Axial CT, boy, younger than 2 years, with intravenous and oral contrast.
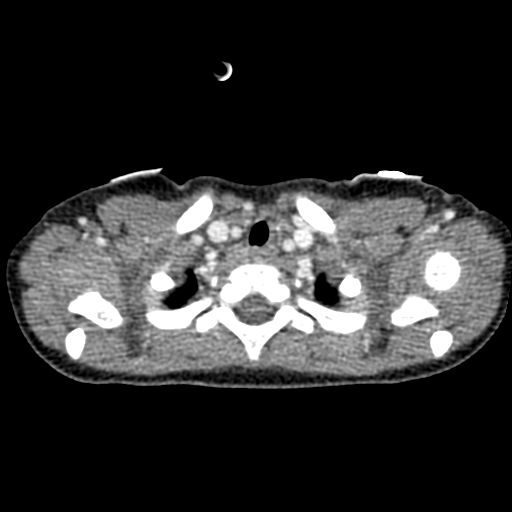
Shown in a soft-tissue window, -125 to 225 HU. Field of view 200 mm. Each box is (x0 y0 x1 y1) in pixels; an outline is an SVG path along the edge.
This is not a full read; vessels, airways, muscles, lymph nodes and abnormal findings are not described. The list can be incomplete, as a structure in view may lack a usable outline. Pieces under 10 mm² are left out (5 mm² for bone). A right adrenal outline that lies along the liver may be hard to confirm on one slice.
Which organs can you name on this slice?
Vertebral canal and esophagus.
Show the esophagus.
At (252 246 279 261).
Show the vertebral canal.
Outline M250 294L262 295L266 297L276 307V311L265 323H244L234 312V306L245 296Z.
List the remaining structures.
- Bone: (65 328 85 358); outline M89 291L97 292L104 300L110 303L117 310L122 319L118 325L109 328L102 327L84 315L69 310L68 307L71 302Z; outline M206 298L211 299V302L196 314L189 324L185 327L170 329L159 328L154 325L147 317V314L151 310H178L194 302H198Z; (150 271 174 291); outline M203 196H207L211 200V210L205 216L203 222L197 227L189 231L179 233L176 230V224L178 220L190 207Z; outline M246 264L274 267L279 273L278 282L287 287L289 295L280 302H272L259 291H250L241 299L228 304L239 322L249 326L264 324L271 321L283 305H289L313 323L312 330L306 332L293 326L290 319L266 340L256 359L250 358L241 339L220 321L205 331L196 329L198 318L222 304L220 293L222 288L231 282L228 278L232 271Z; outline M298 198H306L319 206L327 214L334 224L335 227L333 232L326 233L318 229H315L313 225L300 214L297 206Z; outline M299 298H303L305 300L334 311L348 313L351 312L358 314L360 313L365 317L363 325L360 328L348 333L336 332L333 330L325 329L314 316L298 304Z; (339 274 360 296); outline M410 296H416L426 300L437 310L436 315L424 317L405 325H397L393 323L392 314L399 309Z; outline M437 252L449 253L457 261L460 267L459 276L455 283L444 290L435 289L427 283L425 278L426 264L428 260Z; (430 330 452 356)
- Body surface (skin): outline M142 170L176 177L218 176L243 182L295 177L338 178L377 171L416 176L470 200L510 224L511 272L506 303H510V307L487 342L469 358L441 373L400 383L244 389L95 384L70 378L46 363L26 340L1 281L2 266L17 242L56 204L118 176Z